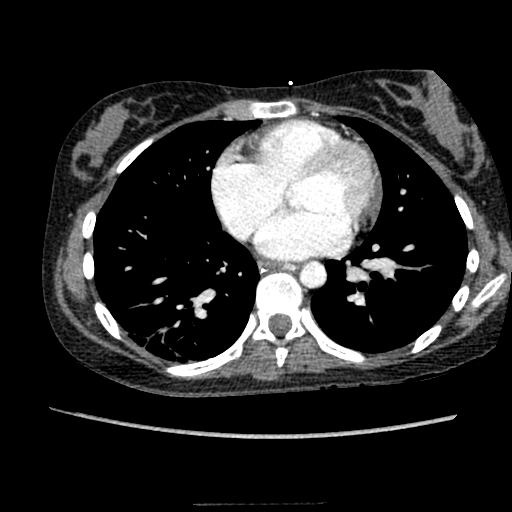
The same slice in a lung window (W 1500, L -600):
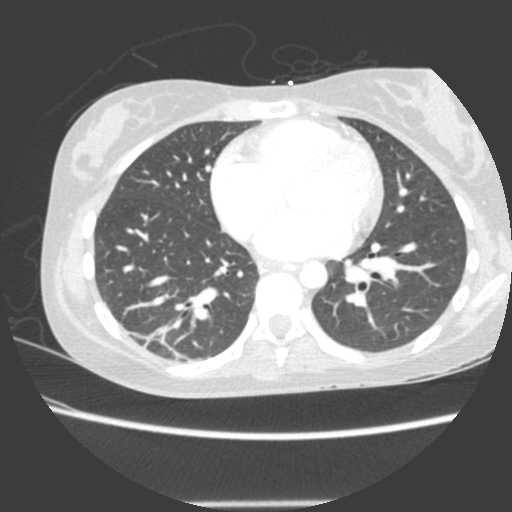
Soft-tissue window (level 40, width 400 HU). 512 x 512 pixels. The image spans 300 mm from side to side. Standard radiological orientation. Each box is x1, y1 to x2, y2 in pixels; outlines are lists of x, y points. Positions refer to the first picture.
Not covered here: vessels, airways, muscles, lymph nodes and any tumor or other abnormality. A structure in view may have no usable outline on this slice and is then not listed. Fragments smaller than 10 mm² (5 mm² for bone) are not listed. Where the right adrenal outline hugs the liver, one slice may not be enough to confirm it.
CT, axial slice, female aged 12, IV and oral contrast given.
Outlined structures:
| Label | Position |
|---|---|
| Right breast | outline [174, 81, 216, 85, 221, 90, 222, 101, 174, 120, 137, 142, 110, 166, 88, 198, 75, 200, 63, 194, 56, 183, 56, 169, 63, 144, 78, 121, 96, 104, 122, 90] |
| Right lung | outline [214, 120, 256, 122, 235, 136, 205, 170, 210, 173, 209, 194, 221, 230, 249, 253, 258, 278, 247, 320, 233, 342, 214, 355, 193, 359, 166, 342, 167, 333, 180, 326, 182, 319, 179, 316, 172, 323, 142, 335, 126, 329, 112, 314, 96, 285, 94, 229, 118, 179, 145, 150, 182, 126] with a hole [128, 228, 139, 229, 148, 235, 148, 239, 144, 240, 135, 232, 130, 234] with a hole [223, 259, 229, 264, 227, 271, 215, 276] with a hole [159, 275, 166, 275, 168, 279, 158, 286, 151, 286, 151, 280] with a hole [206, 287, 215, 288, 218, 294, 206, 305, 210, 316, 205, 320, 197, 319, 193, 327, 190, 323, 192, 312, 177, 310, 175, 305, 183, 303, 187, 306, 187, 299] with a hole [165, 293, 169, 296, 158, 306, 125, 309]; x1=147 y1=340 x2=172 y2=357 |
| Heart | outline [302, 117, 328, 120, 356, 132, 370, 149, 379, 171, 381, 202, 375, 221, 365, 238, 340, 259, 313, 256, 302, 261, 282, 261, 264, 257, 248, 241, 240, 241, 226, 229, 212, 198, 214, 167, 232, 141, 263, 124] |
| Esophagus | x1=258 y1=260 x2=281 y2=274 |
| Spinal canal | x1=269 y1=314 x2=291 y2=335 |
| Left breast | outline [367, 70, 434, 71, 455, 95, 483, 140, 499, 177, 499, 200, 488, 205, 481, 203, 429, 149, 389, 120, 364, 109, 319, 102, 309, 93, 310, 86, 318, 82] |
| Left lung | outline [342, 117, 358, 118, 378, 126, 419, 157, 453, 199, 465, 230, 465, 266, 459, 285, 443, 312, 415, 338, 384, 351, 362, 351, 339, 343, 321, 327, 312, 310, 314, 295, 328, 281, 326, 264, 329, 260, 343, 263, 344, 279, 355, 287, 345, 300, 363, 308, 367, 306, 368, 289, 359, 288, 359, 284, 369, 287, 373, 273, 396, 284, 398, 270, 421, 274, 433, 265, 429, 262, 405, 265, 388, 255, 364, 257, 357, 263, 352, 262, 349, 256, 362, 245, 376, 225, 382, 209, 384, 185, 370, 144] with a hole [375, 241, 381, 247, 374, 253, 371, 245] with a hole [412, 241, 416, 245, 414, 250, 400, 251] |
| Skeleton | x1=82 y1=212 x2=95 y2=237; x1=83 y1=253 x2=93 y2=278; outline [99, 303, 109, 312, 115, 321, 119, 337, 113, 336, 99, 319, 95, 310, 96, 305]; outline [148, 140, 150, 140, 151, 142, 121, 171, 117, 171, 117, 168, 122, 160, 137, 146]; outline [251, 315, 254, 317, 255, 325, 249, 335, 243, 341, 241, 345, 241, 351, 238, 356, 216, 368, 205, 371, 200, 374, 183, 376, 173, 374, 168, 370, 179, 365, 205, 361, 221, 354, 231, 347, 242, 335]; x1=252 y1=102 x2=295 y2=117; outline [275, 273, 289, 274, 296, 281, 300, 288, 301, 297, 297, 309, 300, 312, 303, 309, 307, 310, 315, 325, 328, 339, 339, 346, 358, 353, 361, 357, 360, 361, 355, 362, 339, 358, 323, 350, 301, 320, 299, 323, 304, 332, 300, 336, 288, 339, 286, 334, 291, 329, 292, 322, 291, 318, 284, 313, 277, 312, 268, 318, 268, 329, 274, 336, 273, 340, 254, 338, 254, 332, 260, 324, 257, 292, 262, 280]; x1=275 y1=348 x2=287 y2=365; outline [436, 326, 440, 328, 437, 336, 419, 351, 413, 351, 417, 339, 422, 334]; x1=452 y1=287 x2=468 y2=310; x1=455 y1=196 x2=472 y2=227; x1=467 y1=250 x2=478 y2=271; outline [502, 274, 503, 280, 496, 290, 477, 306, 475, 306, 472, 303, 474, 299, 488, 283] |
| Outer skin contour | outline [375, 68, 434, 70, 473, 121, 500, 177, 501, 191, 510, 211, 510, 300, 495, 342, 484, 355, 444, 373, 387, 385, 336, 386, 313, 391, 228, 397, 174, 397, 113, 381, 79, 363, 64, 348, 50, 324, 44, 305, 42, 248, 58, 154, 72, 127, 89, 108, 119, 90, 164, 80, 191, 80, 228, 87, 279, 87] |